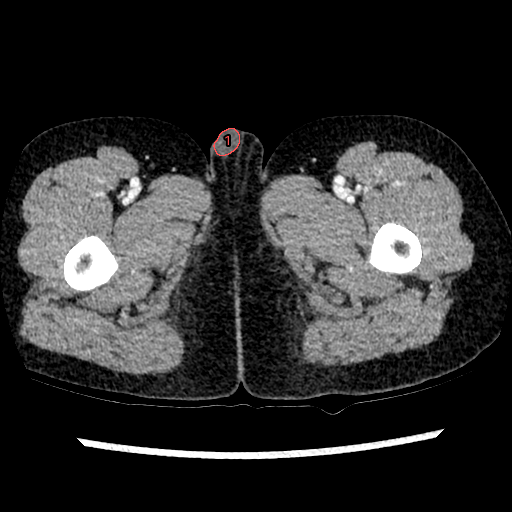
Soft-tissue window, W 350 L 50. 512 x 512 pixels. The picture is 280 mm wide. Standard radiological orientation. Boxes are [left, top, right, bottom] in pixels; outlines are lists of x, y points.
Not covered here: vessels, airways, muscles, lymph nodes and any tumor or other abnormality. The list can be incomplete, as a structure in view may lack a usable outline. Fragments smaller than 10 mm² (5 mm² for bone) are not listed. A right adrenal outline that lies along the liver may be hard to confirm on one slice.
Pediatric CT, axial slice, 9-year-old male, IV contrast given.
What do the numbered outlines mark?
1: gonad (testis)
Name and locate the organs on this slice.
- Gonad (testis): [213, 128, 239, 155]; about 1.6 cm² on this slice
- Skeleton: [63, 236, 117, 290]; [369, 223, 422, 273]
- Outer skin contour: outline 360,114 404,116 444,133 476,167 510,223 510,298 494,340 471,362 426,383 378,395 270,401 237,393 223,399 199,402 150,400 98,391 45,377 26,364 1,299 1,213 18,162 27,145 39,134 76,120 137,116 173,124 202,144 211,142 224,128 236,127 265,146 272,147 308,122